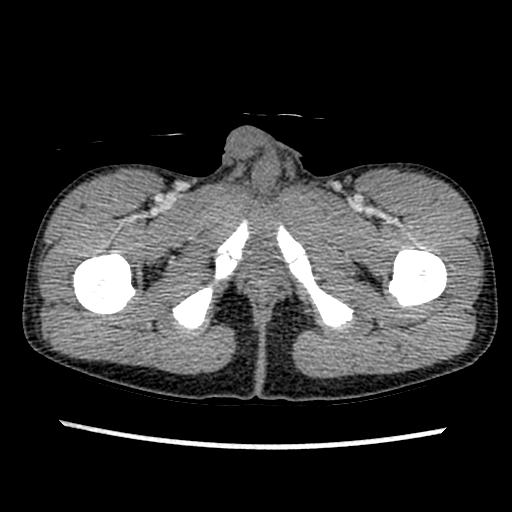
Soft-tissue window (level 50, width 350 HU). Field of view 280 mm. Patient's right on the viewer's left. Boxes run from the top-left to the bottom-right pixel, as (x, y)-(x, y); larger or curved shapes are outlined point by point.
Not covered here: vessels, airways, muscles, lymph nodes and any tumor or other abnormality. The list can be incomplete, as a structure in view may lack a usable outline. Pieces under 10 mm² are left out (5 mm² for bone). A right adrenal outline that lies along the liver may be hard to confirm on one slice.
Transverse CT slice, male, 7 years old, contrast-enhanced.
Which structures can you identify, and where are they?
[{"structure": "rectum", "location": ["outline (264, 271) (273, 274) (273, 286) (269, 298) (266, 302) (262, 302) (257, 298) (254, 291) (252, 280) (253, 276) (256, 273)"]},
{"structure": "gonads (testes)", "location": ["(231, 162)-(245, 177)", "(286, 158)-(295, 177)"]},
{"structure": "right proximal femur", "location": ["outline (107, 255) (116, 255) (124, 259) (129, 267) (130, 283) (134, 290) (133, 295) (126, 304) (113, 313) (97, 312) (88, 308) (80, 301) (75, 289) (75, 273) (79, 266) (91, 258)"]},
{"structure": "left proximal femur", "location": ["outline (403, 250) (427, 252) (441, 261) (445, 271) (445, 282) (441, 292) (437, 296) (414, 304) (401, 304) (399, 302) (391, 289) (391, 283) (394, 278) (397, 256)"]},
{"structure": "other bones", "location": ["outline (204, 288) (209, 288) (211, 291) (211, 298) (204, 319) (197, 327) (186, 327) (175, 318) (173, 314) (173, 309) (192, 294)", "outline (243, 223) (246, 225) (246, 230) (248, 233) (241, 248) (241, 257) (236, 261) (237, 263) (235, 267) (225, 277) (219, 278) (216, 275) (216, 259) (220, 255) (218, 253) (218, 248)", "outline (280, 227) (282, 227) (304, 250) (315, 284) (322, 291) (352, 310) (351, 319) (335, 327) (326, 324) (322, 320) (311, 294) (304, 284) (293, 274) (289, 267) (290, 264) (284, 257) (277, 238)"]},
{"structure": "outer skin contour", "location": ["outline (246, 125) (260, 128) (291, 147) (312, 171) (319, 174) (363, 164) (407, 162) (433, 168) (454, 180) (467, 193) (479, 213) (493, 259) (498, 313) (495, 333) (485, 352) (459, 371) (395, 391) (350, 400) (307, 402) (165, 397) (90, 377) (36, 352) (24, 333) (23, 293) (32, 244) (55, 197) (85, 172) (113, 164) (146, 164) (185, 174) (205, 174) (217, 165) (229, 135)"]}]